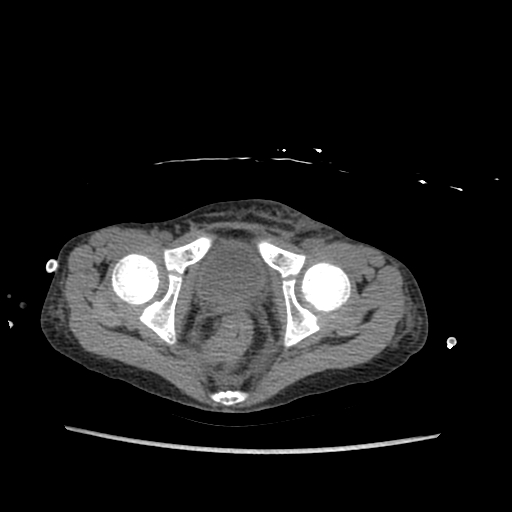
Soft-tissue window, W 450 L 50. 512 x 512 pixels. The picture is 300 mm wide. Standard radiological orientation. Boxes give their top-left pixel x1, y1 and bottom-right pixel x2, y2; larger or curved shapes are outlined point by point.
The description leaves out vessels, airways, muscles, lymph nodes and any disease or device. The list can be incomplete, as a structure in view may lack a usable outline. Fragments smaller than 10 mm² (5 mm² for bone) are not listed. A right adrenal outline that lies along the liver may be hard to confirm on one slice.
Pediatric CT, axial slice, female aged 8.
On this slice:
| Label | Position |
|---|---|
| Right femoral head | x1=111 y1=253 x2=159 y2=304 |
| Urinary bladder | outline [223, 241, 243, 242, 250, 246, 261, 260, 265, 270, 265, 280, 260, 291, 254, 296, 241, 300, 213, 302, 203, 299, 196, 293, 195, 285, 200, 267, 210, 250, 217, 243] |
| Rectum | x1=201 y1=311 x2=253 y2=369 |
| Left femoral head | x1=302 y1=263 x2=350 y2=311 |
| Other bones | outline [171, 274, 181, 278, 174, 307, 173, 329, 175, 333, 175, 340, 173, 343, 169, 343, 163, 339, 140, 319, 143, 311, 148, 306, 155, 301, 159, 302, 163, 299, 169, 287, 169, 276]; outline [201, 237, 207, 238, 210, 241, 210, 244, 206, 252, 197, 261, 187, 265, 181, 273, 174, 269, 169, 270, 167, 268, 164, 256, 165, 251, 184, 246]; x1=212 y1=391 x2=244 y2=404; outline [262, 242, 267, 242, 283, 250, 304, 256, 303, 264, 299, 271, 295, 274, 291, 273, 283, 277, 277, 269, 269, 265, 263, 258, 259, 249, 259, 245]; outline [290, 280, 295, 281, 293, 285, 296, 301, 301, 307, 306, 309, 316, 317, 316, 324, 319, 328, 297, 342, 291, 345, 286, 345, 285, 338, 287, 325, 287, 309, 285, 297, 286, 290, 283, 285, 285, 281, 287, 282] |
| Outer skin contour | outline [251, 198, 284, 204, 398, 260, 415, 279, 423, 298, 427, 313, 427, 335, 423, 344, 398, 367, 370, 381, 308, 395, 253, 413, 213, 413, 175, 403, 97, 373, 61, 353, 48, 340, 40, 314, 60, 253, 73, 238, 113, 224, 155, 223, 209, 204] |